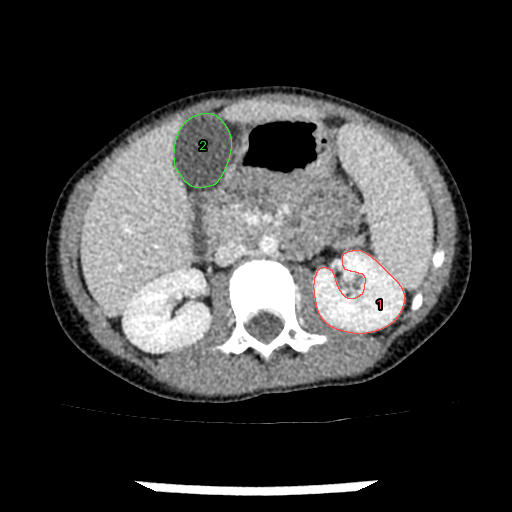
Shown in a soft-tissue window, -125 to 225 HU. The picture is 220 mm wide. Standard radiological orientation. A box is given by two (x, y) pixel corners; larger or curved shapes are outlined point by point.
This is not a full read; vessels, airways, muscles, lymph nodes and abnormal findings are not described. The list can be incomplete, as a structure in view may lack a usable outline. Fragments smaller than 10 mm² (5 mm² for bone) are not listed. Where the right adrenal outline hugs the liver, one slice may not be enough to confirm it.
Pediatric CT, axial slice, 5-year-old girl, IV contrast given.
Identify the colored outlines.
1: left kidney
2: gallbladder
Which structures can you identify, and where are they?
- Liver: outline (174, 121) (179, 123) (173, 137) (171, 163) (186, 195) (190, 260) (186, 265) (149, 278) (130, 296) (122, 311) (110, 317) (98, 305) (84, 276) (81, 256) (84, 218) (96, 188) (114, 161) (133, 144); (221, 100)-(323, 124)
- Right kidney: outline (182, 268) (198, 270) (206, 279) (207, 287) (203, 293) (181, 298) (171, 308) (168, 318) (173, 319) (188, 302) (200, 302) (210, 312) (207, 331) (199, 341) (181, 349) (164, 353) (144, 351) (124, 333) (123, 314) (131, 299) (145, 285)
- Gallbladder: outline (201, 113) (211, 113) (221, 119) (231, 137) (231, 150) (225, 169) (218, 181) (213, 185) (194, 187) (185, 182) (175, 168) (173, 152) (180, 127) (186, 120)
- Duodenum: (188, 190)-(223, 263); (277, 224)-(312, 260)
- Pancreas: (210, 208)-(256, 244); (333, 236)-(365, 248)
- Small intestine: outline (228, 173) (287, 181) (309, 181) (337, 175) (355, 193) (365, 231) (325, 243) (316, 253) (306, 235) (288, 223) (291, 207) (287, 203) (282, 203) (275, 212) (243, 211) (214, 205) (211, 190)
- Stomach: outline (277, 120) (302, 120) (325, 126) (331, 132) (334, 142) (333, 169) (324, 175) (307, 179) (255, 175) (234, 169) (240, 142) (248, 129) (256, 124)
- Spinal canal: (248, 313)-(282, 342)
- Left kidney: outline (352, 250) (361, 250) (375, 259) (399, 283) (404, 293) (404, 303) (396, 319) (375, 331) (353, 333) (336, 329) (321, 318) (316, 307) (313, 284) (316, 272) (321, 267) (332, 270) (339, 289) (346, 297) (354, 298) (362, 293) (364, 276) (344, 269) (342, 265) (343, 253)
- Spleen: outline (349, 123) (358, 123) (381, 133) (397, 148) (415, 174) (429, 204) (433, 221) (431, 256) (425, 276) (415, 289) (402, 284) (374, 251) (364, 196) (344, 167) (338, 150) (338, 131)
- Skeleton: outline (253, 260) (276, 262) (288, 271) (297, 294) (294, 305) (297, 323) (306, 333) (322, 336) (322, 342) (303, 351) (283, 344) (267, 355) (250, 346) (239, 353) (228, 352) (222, 348) (236, 327) (236, 317) (230, 300) (230, 280) (239, 267) with a hole (262, 308) (279, 314) (285, 322) (280, 334) (268, 344) (252, 337) (243, 327) (247, 318); (413, 296)-(421, 307); (433, 252)-(443, 265)
- Outer skin contour: outline (268, 85) (308, 88) (349, 100) (405, 124) (432, 145) (455, 180) (469, 221) (471, 261) (464, 293) (450, 317) (428, 340) (391, 369) (360, 383) (268, 394) (227, 403) (191, 403) (154, 395) (94, 362) (71, 341) (60, 325) (50, 299) (45, 261) (48, 229) (55, 205) (77, 169) (147, 113) (200, 92)